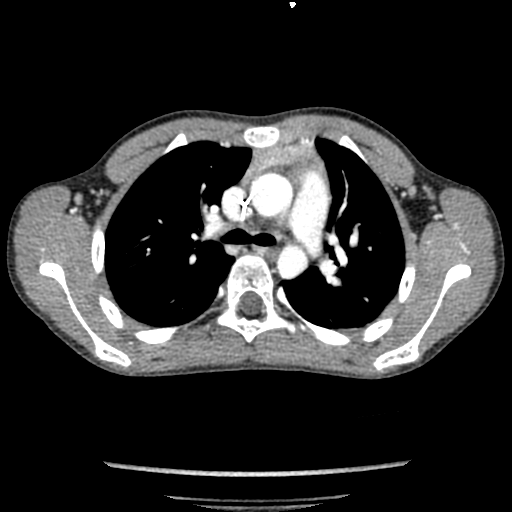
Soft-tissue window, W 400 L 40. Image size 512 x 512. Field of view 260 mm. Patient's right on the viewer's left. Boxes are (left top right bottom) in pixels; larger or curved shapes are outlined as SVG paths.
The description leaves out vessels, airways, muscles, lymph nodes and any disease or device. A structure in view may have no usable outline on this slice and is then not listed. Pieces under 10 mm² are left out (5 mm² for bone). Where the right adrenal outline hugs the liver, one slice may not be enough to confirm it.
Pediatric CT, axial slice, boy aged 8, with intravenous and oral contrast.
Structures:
- Spinal canal: outline M247 292H254L261 299L262 308L257 313L246 314L240 308V298Z
- Right lung: outline M195 142H212L226 149L247 148L251 153L243 174L221 192L218 201H205L206 183L203 181L199 185L197 203L201 226L189 235L193 242H216L233 260L211 302L200 313L182 323L154 325L130 315L116 300L106 273V232L114 213L135 182L163 156Z with a hole M148 233L152 235L148 240L128 251L137 242V237Z with a hole M192 251L198 259L189 266L187 257Z
- Left lung: outline M318 140H327L349 150L372 172L389 199L401 233L403 270L397 288L378 313L361 325L338 326L331 318L328 319L330 326L309 321L292 306L283 285L310 269H316L331 289L344 285L342 278L349 259L336 225L348 206L350 184L342 170L343 195L330 224L334 196L326 161L316 145Z with a hole M356 221L362 224L360 243L357 248L350 249L347 237Z
- Thymus: outline M298 144L309 146L315 151L322 165V170H320L312 163L302 162L261 167L248 171L250 163L257 154L287 145Z
- Esophagus: (264 250 276 260)
- Bones: outline M44 262L56 263L61 267L64 272V278L69 295L82 319L100 339L125 354L130 361L128 365H113L108 360L102 359L96 354L94 341L73 312L67 298L68 295L61 284L55 278L40 273L39 268Z; outline M96 231H99L102 234L104 240L102 267L98 271L95 270L91 257L92 241Z; (100 297 122 328); outline M159 328H169L173 331L163 343H148L137 336V334L140 331Z; (166 133 187 151); outline M246 255L258 256L264 261L272 281L271 301L273 310L278 317L293 325L295 329L293 331L283 325L278 328L261 331L248 341L240 332L219 322V318L230 308L227 301V285L232 268L239 258Z with a hole M250 289L263 298L267 307L268 315L264 322L248 321L244 318L238 320L233 315V307L240 295Z; outline M258 127L276 128L279 133L278 138L273 144L264 147H256L248 143L244 138L245 132L250 128Z; outline M307 323L337 332L345 336L347 338V341L344 344L338 345L326 344L318 337L317 334Z; outline M343 136H347L351 140L363 156L362 158L351 148L342 145L339 142Z; (364 319 391 341); outline M460 263L469 266L470 274L467 277L455 281L446 290L441 298L440 305L435 315L419 340L417 345V357L412 361L396 363L381 369H377L374 365V362L378 357L386 352L406 344L423 327L434 310V307L440 297L446 274L450 268Z; (399 268 414 301)
- Skin surface: outline M313 106L349 110L377 123L399 139L427 167L480 194L495 215L504 250V269L499 286L484 311L425 364L407 373L382 379L276 370L154 377L120 375L106 371L77 354L16 293L6 266V239L15 208L34 188L86 169L127 132L164 114L198 109L258 115Z